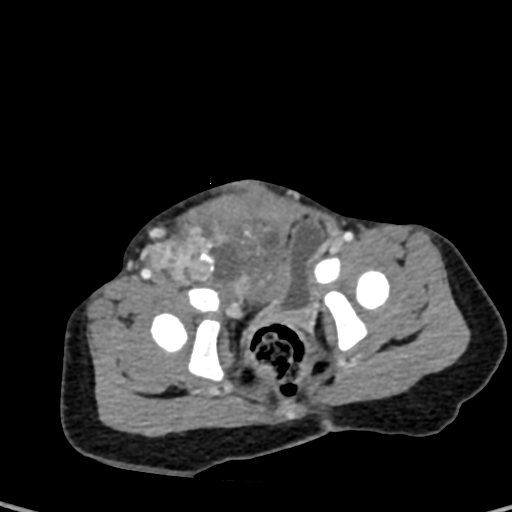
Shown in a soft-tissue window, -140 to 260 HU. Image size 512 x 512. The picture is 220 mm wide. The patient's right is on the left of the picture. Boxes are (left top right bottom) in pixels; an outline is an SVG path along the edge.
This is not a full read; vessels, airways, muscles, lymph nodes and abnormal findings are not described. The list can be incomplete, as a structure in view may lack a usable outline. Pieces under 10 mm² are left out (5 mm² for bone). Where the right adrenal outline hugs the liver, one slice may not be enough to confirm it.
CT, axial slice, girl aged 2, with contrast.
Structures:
The head of the right femur is at (152 312 187 352); area 2.0 cm². Rectum: outline M267 318L293 323L304 333L311 345L299 395L292 402L283 401L278 397L271 379L246 350V340L251 329Z; area 6.8 cm². Bladder: outline M305 218L318 221L324 236L311 269L316 302L314 308L306 314L287 315L274 311L269 306L282 292L286 282L292 228Z; area 5.6 cm². Head of the left femur: (356 270 389 309); area 1.9 cm². The remaining bones are at (188 289 218 311); (189 320 223 380); (314 258 339 283); outline M331 291L338 292L344 296L356 316L363 323L366 330L365 335L361 339L345 350L341 349L338 345V332L336 322L324 299L325 296Z. Body surface (skin) at outline M238 180L278 184L350 216L422 226L443 236L459 251L505 322L510 344L487 383L446 426L420 436L361 431L334 433L188 476L161 475L106 465L82 455L73 447L64 432L60 415L64 335L73 311L114 274L134 236L151 219L196 193Z.